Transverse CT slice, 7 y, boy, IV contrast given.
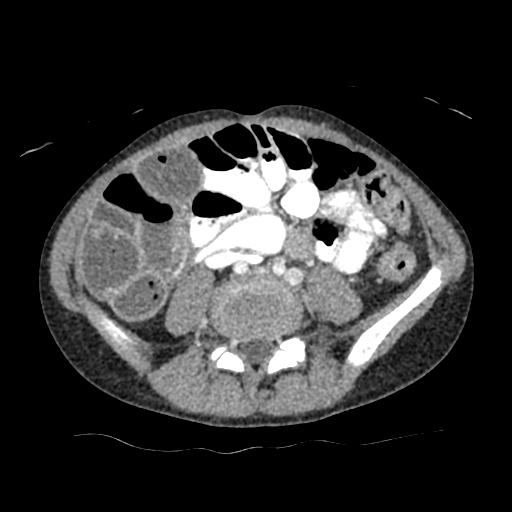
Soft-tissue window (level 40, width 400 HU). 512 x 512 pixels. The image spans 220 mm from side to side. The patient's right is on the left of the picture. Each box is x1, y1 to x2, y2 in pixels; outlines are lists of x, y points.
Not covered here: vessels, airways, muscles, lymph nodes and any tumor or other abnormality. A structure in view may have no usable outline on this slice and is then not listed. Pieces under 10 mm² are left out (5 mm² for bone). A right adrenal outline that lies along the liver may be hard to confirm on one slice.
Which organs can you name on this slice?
Small intestine and large intestine.
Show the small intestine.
Outline [233, 122, 266, 124, 296, 134, 306, 142, 313, 165, 311, 181, 320, 194, 351, 188, 360, 195, 365, 206, 389, 231, 387, 238, 378, 237, 374, 241, 361, 270, 348, 275, 323, 259, 302, 260, 278, 252, 257, 264, 237, 260, 227, 268, 219, 268, 198, 263, 178, 285, 170, 289, 168, 269, 177, 235, 176, 211, 204, 182, 202, 165, 185, 143]; 40.3 cm².
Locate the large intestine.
Outline [171, 146, 183, 146, 194, 155, 202, 169, 202, 182, 173, 212, 174, 240, 165, 271, 168, 286, 165, 305, 152, 317, 126, 322, 115, 314, 107, 301, 95, 298, 84, 282, 78, 262, 81, 231, 94, 202, 111, 180, 145, 155]; outline [310, 137, 344, 144, 378, 162, 392, 176, 409, 204, 412, 213, 409, 232, 398, 232, 376, 215, 354, 187, 341, 186, 325, 192, 320, 191, 313, 180, 315, 164, 307, 144]; outline [398, 242, 403, 242, 407, 244, 413, 250, 415, 255, 415, 267, 412, 273, 407, 279, 400, 282, 391, 281, 384, 278, 378, 270, 378, 260, 380, 256, 387, 248]; 36.4 cm².
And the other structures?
- Bones: x1=103 y1=319 x2=126 y2=338; x1=211 y1=347 x2=243 y2=371; outline [292, 338, 297, 338, 303, 342, 304, 358, 301, 361, 298, 361, 294, 366, 281, 368, 269, 373, 269, 361, 274, 354, 281, 348, 280, 344]; outline [434, 267, 440, 271, 439, 285, 390, 329, 367, 360, 358, 365, 352, 363, 348, 357, 360, 336, 407, 299]
- Skin surface: outline [286, 105, 320, 110, 364, 134, 405, 164, 461, 225, 472, 253, 473, 289, 465, 323, 451, 349, 426, 374, 394, 393, 323, 419, 288, 426, 236, 428, 205, 425, 131, 405, 94, 386, 71, 365, 56, 344, 40, 300, 42, 250, 63, 207, 123, 148, 166, 120, 205, 110, 250, 118]